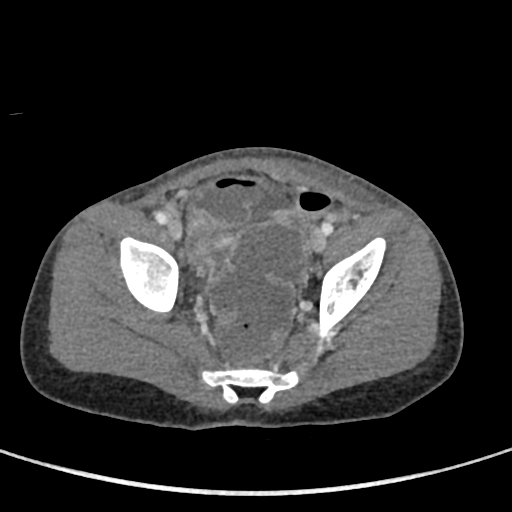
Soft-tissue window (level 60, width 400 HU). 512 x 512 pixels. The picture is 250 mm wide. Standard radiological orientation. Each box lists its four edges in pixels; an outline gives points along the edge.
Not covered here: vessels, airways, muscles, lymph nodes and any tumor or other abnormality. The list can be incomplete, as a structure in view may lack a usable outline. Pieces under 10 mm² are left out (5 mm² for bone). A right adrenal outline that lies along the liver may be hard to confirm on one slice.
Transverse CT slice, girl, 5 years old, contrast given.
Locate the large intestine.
Outline (230, 174) (262, 178) (269, 185) (266, 195) (254, 210) (251, 219) (255, 223) (292, 224) (300, 212) (299, 194) (305, 190) (323, 192) (332, 200) (330, 209) (307, 229) (307, 257) (296, 276) (296, 303) (291, 308) (291, 324) (286, 331) (253, 311) (230, 309) (217, 312) (213, 306) (211, 289) (222, 276) (234, 235) (229, 230) (217, 231) (211, 215) (188, 200) (195, 187) (217, 176).
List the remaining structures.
- Rectum: outline (232, 311) (251, 312) (265, 318) (278, 328) (280, 333) (279, 346) (269, 360) (255, 366) (243, 366) (228, 360) (222, 355) (216, 339) (216, 322) (221, 316)
- Uterus and cervix: left=213, top=232, right=232, bottom=249
- Skeleton: outline (127, 237) (161, 248) (177, 264) (177, 291) (173, 305) (168, 311) (160, 312) (145, 306) (128, 288) (120, 265) (120, 243); outline (250, 369) (264, 370) (268, 372) (274, 370) (283, 374) (295, 372) (297, 382) (289, 388) (276, 391) (266, 402) (262, 402) (259, 399) (268, 388) (266, 385) (239, 385) (227, 383) (226, 385) (237, 397) (236, 401) (230, 402) (224, 397) (223, 386) (220, 383) (212, 386) (203, 378) (204, 372) (213, 373) (218, 371) (224, 372) (229, 370); outline (376, 238) (384, 240) (385, 248) (375, 278) (354, 306) (328, 330) (333, 333) (322, 337) (319, 334) (319, 312) (325, 275) (336, 264)
- Outer skin contour: outline (240, 147) (283, 148) (320, 158) (390, 193) (424, 221) (449, 262) (461, 303) (462, 348) (447, 379) (409, 407) (387, 417) (285, 429) (224, 427) (190, 430) (159, 427) (88, 413) (41, 394) (24, 371) (20, 331) (36, 272) (57, 233) (82, 210) (112, 194) (200, 156)